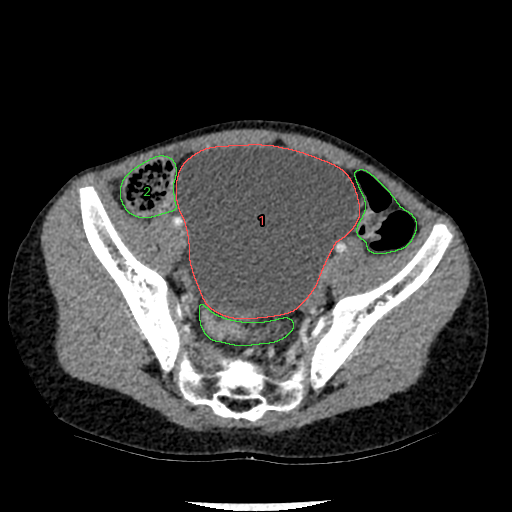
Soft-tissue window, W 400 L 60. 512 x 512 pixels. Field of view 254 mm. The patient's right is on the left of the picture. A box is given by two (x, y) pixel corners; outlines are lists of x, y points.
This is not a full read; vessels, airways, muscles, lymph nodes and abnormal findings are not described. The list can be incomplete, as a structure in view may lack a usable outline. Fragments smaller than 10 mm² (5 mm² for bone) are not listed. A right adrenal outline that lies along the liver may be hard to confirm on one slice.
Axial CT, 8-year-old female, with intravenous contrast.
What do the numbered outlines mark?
1: urinary bladder
2: large intestine
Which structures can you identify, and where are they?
Large intestine: outline (159, 155) (167, 156) (175, 163) (176, 175) (173, 183) (173, 193) (176, 208) (151, 217) (135, 216) (125, 209) (120, 199) (122, 180) (132, 169); outline (200, 304) (203, 304) (219, 316) (242, 322) (263, 322) (287, 317) (292, 320) (293, 328) (282, 339) (269, 343) (234, 345) (215, 341) (204, 333) (200, 325); outline (359, 169) (366, 170) (373, 175) (399, 205) (415, 218) (415, 233) (405, 247) (386, 253) (373, 253) (367, 249) (366, 243) (357, 235) (356, 228) (365, 209) (364, 198) (354, 176) (354, 172); 20.6 cm²
Urinary bladder: outline (248, 144) (296, 150) (339, 167) (353, 183) (359, 217) (353, 228) (335, 243) (315, 287) (296, 309) (274, 316) (233, 318) (214, 311) (202, 298) (190, 265) (187, 231) (176, 200) (176, 180) (183, 163) (200, 150); 60.5 cm²
Bones: outline (87, 186) (91, 186) (97, 194) (113, 228) (131, 254) (160, 275) (166, 283) (167, 307) (179, 338) (176, 357) (168, 370) (162, 367) (120, 288) (89, 244) (83, 227) (79, 192) (80, 188); outline (184, 357) (189, 362) (192, 370) (200, 376) (195, 384) (189, 380) (183, 382) (184, 390) (191, 393) (196, 399) (211, 400) (214, 394) (222, 388) (219, 384) (221, 376) (217, 374) (226, 370) (228, 364) (237, 360) (250, 364) (256, 373) (263, 376) (261, 388) (257, 393) (264, 398) (267, 405) (272, 406) (286, 406) (297, 399) (299, 389) (294, 387) (285, 389) (281, 384) (290, 380) (303, 369) (301, 372) (302, 379) (299, 382) (302, 386) (300, 390) (301, 398) (290, 409) (269, 409) (253, 421) (244, 417) (223, 417) (215, 413) (209, 405) (195, 404) (184, 396) (179, 384) (180, 364) with a hole (236, 385) (248, 387) (252, 392) (249, 396) (258, 397) (263, 402) (240, 414) (230, 411) (216, 399) (216, 396) (219, 394) (229, 395) (227, 388); outline (437, 224) (445, 225) (451, 238) (428, 278) (379, 318) (329, 378) (321, 386) (314, 387) (316, 383) (311, 379) (312, 357) (316, 346) (332, 326) (332, 312) (336, 304) (345, 297) (369, 292) (395, 276) (411, 261); (313, 318)-(324, 335)
Skin surface: outline (245, 119) (301, 124) (356, 146) (441, 208) (460, 229) (486, 292) (487, 347) (470, 391) (435, 426) (393, 445) (338, 457) (180, 456) (135, 449) (85, 433) (59, 417) (42, 395) (22, 358) (7, 309) (16, 253) (40, 211) (69, 179) (83, 170) (191, 130)